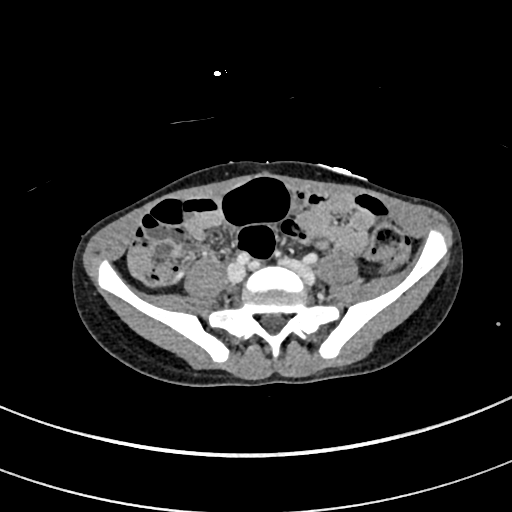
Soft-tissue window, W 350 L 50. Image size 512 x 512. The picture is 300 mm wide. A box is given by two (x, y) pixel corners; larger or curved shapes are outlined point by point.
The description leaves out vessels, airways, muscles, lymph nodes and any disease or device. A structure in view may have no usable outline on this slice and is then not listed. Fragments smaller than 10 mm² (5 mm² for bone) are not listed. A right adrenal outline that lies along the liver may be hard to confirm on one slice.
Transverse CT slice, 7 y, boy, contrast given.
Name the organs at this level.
Small intestine and large intestine.
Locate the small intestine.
Outline (167, 197) (218, 198) (223, 220) (206, 228) (202, 242) (207, 250) (165, 258) (174, 264) (186, 265) (187, 269) (179, 280) (164, 285) (170, 274) (168, 268) (147, 268) (138, 279) (130, 272) (127, 258) (130, 240) (139, 220) (152, 205); outline (295, 187) (329, 194) (339, 191) (353, 194) (370, 193) (386, 205) (390, 219) (372, 225) (368, 229) (370, 238) (362, 253) (340, 249) (328, 238) (307, 228) (292, 213); 32.6 cm².
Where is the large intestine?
Outline (151, 268) (164, 268) (168, 271) (167, 277) (160, 285) (149, 287) (142, 282) (141, 275) (146, 270); outline (261, 175) (274, 176) (288, 185) (292, 193) (289, 216) (328, 241) (330, 245) (327, 248) (304, 245) (283, 234) (277, 223) (271, 226) (277, 241) (270, 258) (257, 260) (236, 248) (237, 230) (226, 221) (221, 198) (230, 188); outline (381, 224) (395, 226) (403, 231) (409, 237) (411, 242) (411, 248) (405, 261) (388, 273) (380, 272) (382, 264) (377, 261) (371, 261) (365, 256) (365, 252) (371, 242) (372, 233) (375, 228); 24.4 cm².
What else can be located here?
- Bones: outline (105, 260) (129, 290) (141, 300) (168, 311) (195, 316) (203, 330) (221, 342) (228, 350) (227, 358) (220, 362) (214, 361) (206, 350) (183, 334) (101, 287) (98, 281) (99, 268); outline (247, 303) (256, 305) (273, 304) (276, 306) (290, 306) (300, 303) (306, 308) (315, 306) (334, 307) (338, 311) (338, 316) (335, 319) (321, 323) (312, 332) (306, 333) (303, 330) (304, 337) (291, 331) (280, 342) (278, 353) (275, 356) (269, 342) (257, 333) (253, 333) (246, 338) (242, 335) (237, 336) (230, 333) (223, 327) (210, 324) (209, 317) (212, 313) (240, 309) with a hole (271, 311) (296, 312) (297, 314) (277, 335) (270, 336) (251, 315) (256, 312); outline (268, 267) (280, 267) (292, 271) (297, 275) (302, 283) (301, 290) (297, 292) (277, 288) (271, 288) (261, 291) (250, 290) (247, 287) (249, 278) (258, 270); outline (431, 231) (435, 231) (443, 237) (446, 247) (445, 253) (428, 271) (392, 302) (372, 316) (343, 344) (334, 357) (323, 357) (319, 351) (320, 347) (339, 325) (348, 309) (357, 303) (385, 294) (398, 286) (414, 268)
- Skin surface: outline (285, 160) (342, 168) (381, 188) (433, 202) (451, 216) (461, 239) (463, 265) (455, 299) (437, 328) (404, 356) (376, 371) (308, 383) (264, 386) (193, 387) (168, 383) (132, 369) (101, 347) (84, 325) (74, 300) (72, 267) (84, 234) (106, 216) (197, 170) (233, 161)